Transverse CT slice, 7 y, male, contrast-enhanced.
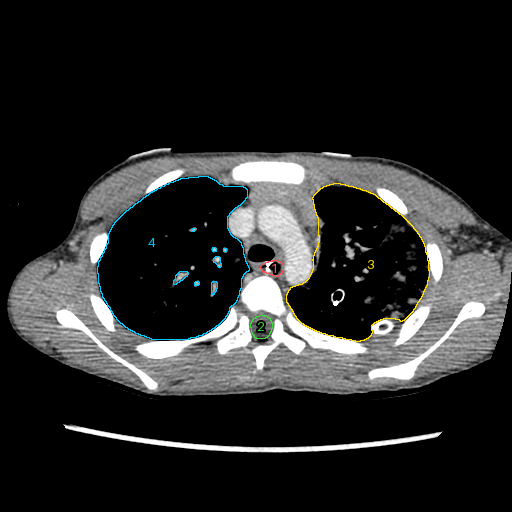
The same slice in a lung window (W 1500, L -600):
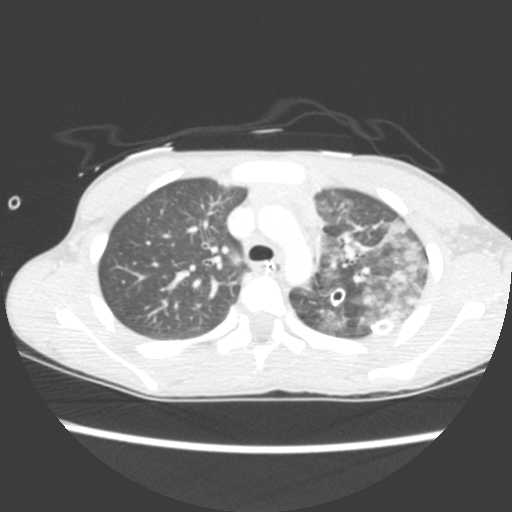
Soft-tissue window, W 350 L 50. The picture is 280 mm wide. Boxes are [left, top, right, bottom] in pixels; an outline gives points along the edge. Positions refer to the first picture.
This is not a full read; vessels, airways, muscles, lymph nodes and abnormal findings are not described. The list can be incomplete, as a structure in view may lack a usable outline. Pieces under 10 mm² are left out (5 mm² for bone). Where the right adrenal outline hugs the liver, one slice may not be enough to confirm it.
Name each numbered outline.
1: esophagus
2: vertebral canal
3: left lung
4: right lung
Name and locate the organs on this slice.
| Label | Position |
|---|---|
| Right lung | outline 198,176 208,176 224,186 247,189 245,200 227,217 227,227 241,242 249,270 241,279 236,302 214,328 188,339 151,339 128,329 113,315 100,291 98,261 112,225 126,210 169,182 with a hole 180,271 188,273 174,284 175,276; area 56.0 cm² |
| Vertebral canal | [250, 315, 272, 338] |
| Thymus | outline 265,183 292,185 303,189 308,194 313,203 316,224 314,226 306,225 297,207 286,201 274,200 261,205 253,206 250,202 251,188; area 4.3 cm² |
| Esophagus | [260, 260, 283, 276] |
| Left lung | outline 333,183 373,193 401,214 421,237 429,263 427,285 413,311 402,321 384,318 375,322 371,326 371,335 360,341 327,335 304,325 286,302 290,287 304,282 313,268 312,259 319,236 312,197 320,188; area 45.6 cm² |
| Bone | outline 61,309 66,309 70,311 104,346 123,360 142,371 151,378 157,385 153,389 150,389 135,372 121,362 114,359 82,330 73,327 62,326 56,317 57,312; [90, 234, 107, 262]; outline 92,296 98,297 103,301 108,308 112,316 113,330 107,329 96,315 91,304; outline 232,308 236,313 237,320 232,328 219,336 207,337 197,341 193,341 181,348 175,355 163,358 148,357 138,349 138,347 143,344 151,342 185,341 201,338 219,326 228,317; [147, 170, 181, 191]; outline 242,316 245,316 248,319 248,327 251,335 250,340 243,346 231,348 225,353 220,353 217,345 218,342 239,327 239,320; [232, 161, 304, 183]; [242, 276, 284, 314]; [252, 344, 276, 368]; outline 276,320 279,320 281,322 284,332 293,338 303,342 304,346 299,353 296,353 290,349 282,340 275,340 271,336 274,330; outline 290,313 293,318 303,326 320,334 354,342 360,346 362,350 355,353 341,353 334,351 328,347 319,348 312,346 304,338 295,333 290,327 287,321 287,316; outline 473,301 483,304 483,313 480,316 470,317 462,320 449,335 416,366 413,375 410,378 401,379 392,376 377,376 370,378 368,374 372,370 379,368 388,368 407,363 424,353 446,333 455,321 462,308 468,302; outline 380,189 385,189 395,194 402,201 407,210 404,213 402,213 385,201 378,194 378,190; outline 421,307 426,307 428,309 428,314 423,323 410,338 400,344 397,344 396,342 400,336 406,320 416,310; [426, 245, 442, 279] |
| Body surface (skin) | outline 154,149 183,152 338,152 388,158 426,173 510,236 510,301 493,349 478,365 422,387 347,395 275,391 158,396 90,375 44,355 22,339 10,321 7,299 12,282 25,265 65,237 84,194 101,175 135,154 |